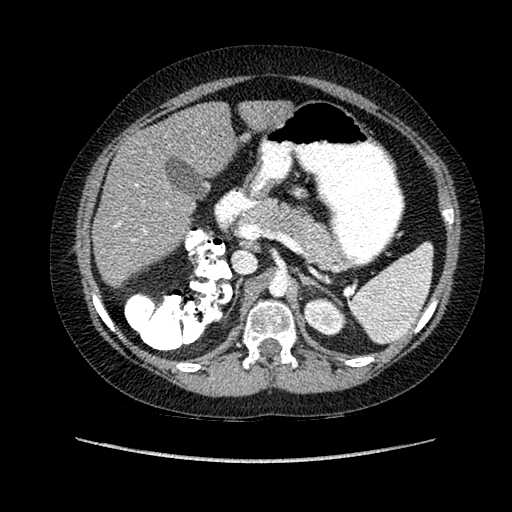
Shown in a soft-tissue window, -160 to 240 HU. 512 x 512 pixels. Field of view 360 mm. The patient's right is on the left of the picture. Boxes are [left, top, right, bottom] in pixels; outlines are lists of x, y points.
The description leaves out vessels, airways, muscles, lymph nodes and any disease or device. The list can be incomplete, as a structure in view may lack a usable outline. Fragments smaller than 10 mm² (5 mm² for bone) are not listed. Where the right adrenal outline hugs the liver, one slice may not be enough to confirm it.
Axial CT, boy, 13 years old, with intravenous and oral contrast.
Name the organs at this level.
Liver, large intestine, gallbladder, duodenum, right adrenal gland, pancreas, stomach, spinal canal, small intestine, left adrenal gland, left kidney and spleen.
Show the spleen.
Outline 426,240 431,240 433,244 431,281 414,324 393,341 374,343 350,313 349,304 352,298 370,279; about 25.7 cm² on this slice.
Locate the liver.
Outline 280,100 289,100 291,107 265,128 255,131 215,175 201,173 176,152 166,155 163,169 167,182 195,201 189,232 171,252 140,269 121,285 109,287 96,263 92,229 110,167 122,144 147,126 187,108 214,101 229,104 233,132 239,138 249,129 239,113 239,103; about 78.4 cm² on this slice.
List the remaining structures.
Large intestine: outline 198,226 213,230 227,240 234,282 232,301 225,307 222,317 207,326 193,343 168,352 158,351 146,345 125,321 122,303 135,291 157,300 174,288 187,288 194,267 185,242; about 36.1 cm² on this slice
Gallbladder: outline 173,154 179,156 202,177 203,180 201,184 207,192 203,198 199,199 175,187 169,181 165,168 165,160 169,155; about 5.5 cm² on this slice
Duodenum: outline 237,186 240,186 251,199 259,200 259,202 255,206 239,214 230,223 227,231 225,232 216,223 214,204 223,194; about 5.5 cm² on this slice
Right adrenal gland: outline 241,279 243,281 235,305 228,316 226,316 228,310 234,303 236,294 236,282
Pancreas: outline 266,198 281,201 326,227 336,244 333,253 335,264 329,265 306,254 289,235 278,230 265,229 256,223 242,223 233,234 231,230 232,223 248,210 257,207; [238, 240, 260, 253]; about 15.8 cm² on this slice
Stomach: outline 317,99 335,103 351,113 383,147 396,167 395,174 405,199 403,213 389,245 366,264 344,262 330,222 330,211 317,194 316,181 295,156 288,174 264,195 252,197 243,185 256,162 260,142 267,131 299,105; about 70.0 cm² on this slice
Spinal canal: [258, 338, 282, 357]
Small intestine: [286, 185, 309, 199]; about 1.4 cm² on this slice
Left adrenal gland: outline 297,270 299,270 326,287 339,299 340,302 338,303 326,293 316,287 307,286 303,289 302,282 297,273; about 1.8 cm² on this slice
Left kidney: [304, 299, 345, 334]; about 5.5 cm² on this slice
Skeleton: outline 94,296 99,300 108,317 111,320 113,329 111,329 108,326 97,312 93,301; [177, 363, 199, 372]; [243, 302, 296, 367]; [346, 357, 373, 366]; outline 432,302 436,303 431,316 423,326 418,331 416,331 415,329 418,322; [443, 209, 453, 222]
Outer skin contour: outline 242,44 320,48 349,56 379,70 405,89 425,110 462,159 475,186 483,220 485,255 481,286 473,311 460,337 441,363 413,388 379,405 338,417 296,419 270,416 239,421 195,419 157,409 128,397 104,380 80,353 58,313 50,281 52,218 64,178 80,150 116,105 156,71 200,52